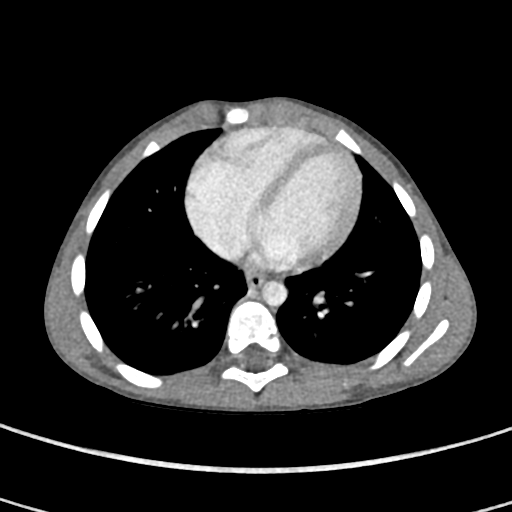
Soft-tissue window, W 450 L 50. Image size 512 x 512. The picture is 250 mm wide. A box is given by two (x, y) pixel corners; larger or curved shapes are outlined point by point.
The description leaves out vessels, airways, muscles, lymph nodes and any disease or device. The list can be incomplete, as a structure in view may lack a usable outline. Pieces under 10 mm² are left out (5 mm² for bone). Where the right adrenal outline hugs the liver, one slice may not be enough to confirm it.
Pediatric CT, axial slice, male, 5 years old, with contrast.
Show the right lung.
Outline (202, 130) (219, 130) (219, 133) (189, 166) (183, 187) (183, 211) (193, 235) (212, 254) (241, 273) (245, 292) (232, 304) (221, 345) (208, 361) (171, 373) (150, 373) (127, 363) (104, 340) (86, 300) (86, 258) (94, 231) (112, 195) (130, 173) (142, 161) (179, 138) with a hole (138, 279) (144, 282) (141, 286) (150, 283) (152, 289) (126, 298) with a hole (202, 293) (206, 299) (195, 314) (197, 318) (204, 319) (200, 326) (196, 330) (179, 326) (171, 331) (172, 323) (176, 319) (181, 320) (191, 303).
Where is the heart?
Outline (270, 125) (302, 128) (337, 142) (351, 155) (361, 177) (357, 214) (343, 242) (319, 263) (296, 273) (262, 271) (220, 256) (193, 231) (185, 206) (192, 168) (211, 144) (235, 129).
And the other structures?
- Spinal canal: outline (251, 344) (257, 344) (265, 350) (266, 362) (263, 366) (259, 368) (249, 367) (243, 359) (247, 347)
- Esophagus: (249, 273)-(265, 289)
- Left lung: outline (358, 158) (364, 160) (391, 188) (413, 227) (421, 259) (419, 285) (407, 317) (393, 338) (378, 351) (350, 363) (311, 359) (296, 351) (284, 338) (276, 316) (290, 294) (286, 280) (321, 268) (352, 234) (364, 194) (364, 175) with a hole (367, 269) (375, 271) (365, 282) (354, 275) (356, 271) with a hole (320, 289) (326, 292) (331, 309) (322, 320) (317, 318) (311, 305) (312, 296)
- Bones: outline (79, 255) (82, 256) (84, 262) (84, 284) (82, 290) (78, 294) (76, 294) (71, 284) (71, 269) (75, 259); outline (82, 312) (88, 314) (99, 333) (102, 341) (101, 351) (97, 350) (90, 343) (84, 333) (80, 322) (80, 314); (86, 191)-(108, 232); outline (119, 364) (129, 366) (145, 374) (157, 378) (161, 383) (157, 387) (143, 387) (136, 385) (121, 374) (116, 367); (144, 141)-(159, 155); outline (276, 364) (281, 364) (286, 367) (287, 372) (283, 375) (270, 380) (257, 391) (254, 391) (241, 381) (231, 378) (224, 378) (222, 376) (222, 374) (226, 370) (232, 367) (235, 367) (245, 372) (256, 374) (267, 371); (227, 108)-(247, 123); outline (245, 302) (256, 302) (261, 304) (272, 317) (279, 343) (279, 346) (275, 351) (270, 351) (255, 341) (249, 343) (237, 353) (233, 353) (230, 350) (228, 344) (230, 338) (228, 329) (231, 317) (235, 309); (336, 130)-(360, 152); outline (406, 331) (409, 333) (409, 335) (401, 348) (386, 363) (373, 369) (372, 366) (375, 364) (379, 354) (395, 338); (394, 183)-(415, 216); outline (442, 320) (447, 320) (448, 322) (448, 326) (445, 332) (437, 340) (430, 344) (409, 365) (405, 365) (404, 362) (430, 336); (414, 282)-(431, 317); (420, 235)-(434, 268)
- Skin surface: outline (274, 96) (302, 100) (350, 120) (378, 140) (407, 171) (441, 227) (471, 287) (475, 324) (463, 352) (438, 375) (402, 391) (352, 405) (312, 409) (247, 411) (172, 405) (127, 397) (77, 373) (56, 352) (50, 341) (44, 321) (44, 298) (62, 241) (100, 173) (135, 136) (185, 106) (204, 100) (245, 101)